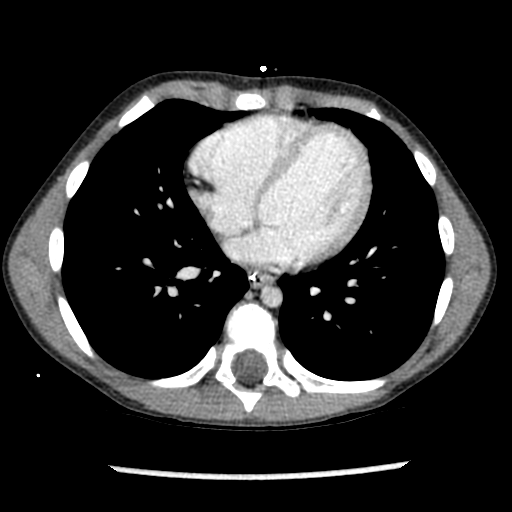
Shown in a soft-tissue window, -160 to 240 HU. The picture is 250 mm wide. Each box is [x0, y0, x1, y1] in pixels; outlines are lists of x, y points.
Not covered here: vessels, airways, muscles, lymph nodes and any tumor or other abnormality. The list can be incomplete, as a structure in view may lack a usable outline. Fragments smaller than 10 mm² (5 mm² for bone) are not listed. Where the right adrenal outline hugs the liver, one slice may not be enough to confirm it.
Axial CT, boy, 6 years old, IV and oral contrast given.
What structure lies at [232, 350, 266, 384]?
Spinal canal.
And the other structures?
- Right lung: outline 167,100 185,100 217,112 239,114 234,119 219,121 210,133 190,145 181,165 181,179 187,196 223,256 243,271 247,288 228,309 217,338 194,365 175,375 143,377 107,361 93,347 82,328 62,279 64,222 68,207 98,153 129,124 with a hole 168,195 174,201 174,208 159,210 155,203 163,202 with a hole 145,255 160,270 159,274 137,262 with a hole 182,265 206,265 208,268 196,280 185,284 168,280 with a hole 213,269 220,269 222,274 209,284 206,280 with a hole 166,282 175,283 180,296 170,298 163,291 152,300 152,286
- Left lung: outline 323,108 348,110 388,128 409,151 431,189 437,209 443,276 427,330 404,361 382,375 367,379 333,379 311,371 294,356 280,332 280,310 284,302 280,280 315,272 330,263 362,227 374,191 370,149 351,126 314,114 with a hole 376,243 378,250 364,260 367,250 with a hole 350,277 358,279 358,288 345,286 with a hole 311,285 322,289 313,298 307,291 with a hole 345,295 354,296 356,302 352,306 345,304 with a hole 326,308 333,316 330,322 321,318
- Heart: outline 263,113 345,128 362,143 367,153 369,197 360,223 338,250 305,271 279,273 257,263 232,261 206,223 186,185 186,161 200,141 234,122
- Esophagus: [248, 269, 269, 289]
- Skeleton: [49, 229, 63, 269]; outline 61,298 69,306 77,323 83,332 89,350 91,352 90,355 87,354 76,343 68,331 59,309 59,300; outline 83,162 87,163 86,173 74,193 69,196 66,190 67,179 71,172; [120, 96, 153, 125]; outline 211,348 214,348 216,356 213,366 194,383 179,387 164,387 156,383 160,380 178,376 189,371 205,357; outline 248,304 254,304 269,314 273,322 272,343 276,352 277,366 286,377 296,383 299,389 297,395 291,396 275,384 266,385 263,382 268,372 265,356 253,347 237,351 230,362 230,369 235,379 231,385 238,391 260,394 249,411 246,410 243,402 216,377 225,347 235,342 229,334 229,322 238,308; [236, 93, 265, 109]; outline 287,351 303,368 322,378 344,382 380,381 381,384 372,390 357,393 307,391 285,367 283,358; [367, 109, 379, 118]; [415, 152, 435, 184]; outline 448,278 452,282 452,290 445,311 441,319 438,322 436,322 435,310 438,301 438,296 442,284; [438, 217, 454, 253]
- Outer skin contour: outline 181,70 340,80 380,95 419,129 477,212 491,240 496,260 496,278 489,302 468,339 445,363 388,403 369,411 295,429 227,430 199,427 127,409 60,364 38,345 1,285 1,247 34,194 109,102 143,78